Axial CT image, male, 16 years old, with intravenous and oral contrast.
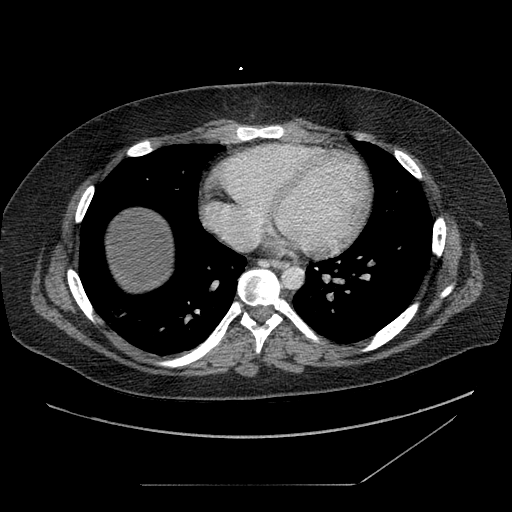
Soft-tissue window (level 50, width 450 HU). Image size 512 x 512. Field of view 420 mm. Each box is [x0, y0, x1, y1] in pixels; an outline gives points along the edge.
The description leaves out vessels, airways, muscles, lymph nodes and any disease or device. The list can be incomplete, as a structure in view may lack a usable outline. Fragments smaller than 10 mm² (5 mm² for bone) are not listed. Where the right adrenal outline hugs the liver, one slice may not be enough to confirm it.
On this slice:
Vertebral canal: outline 259,306 266,306 270,310 268,318 261,322 254,318 252,315 252,310. Right lung: outline 173,144 218,144 222,147 201,171 197,188 197,217 209,234 243,256 246,262 236,280 231,304 209,334 189,349 159,355 129,342 95,310 80,278 80,228 96,188 120,162 with a hole 130,205 145,205 161,213 172,227 176,245 173,275 165,284 142,296 129,296 118,289 109,274 103,252 105,226 118,211 with a hole 214,279 218,279 220,284 211,292 208,288 with a hole 197,307 200,313 195,315 193,310 with a hole 187,313 194,317 185,324 183,318. The left lung is at outline 354,141 368,142 384,150 419,183 431,215 431,253 419,287 397,316 372,335 339,343 311,327 298,314 292,300 306,282 307,268 311,264 337,258 347,250 372,213 376,198 374,179 with a hole 372,258 376,264 368,268 365,264 with a hole 365,272 371,275 368,282 358,278 with a hole 322,273 343,277 346,282 342,285 324,284 with a hole 329,291 334,293 331,302 325,298. Heart at outline 282,139 341,144 363,158 373,183 373,205 362,231 343,251 313,261 245,257 202,227 199,180 206,164 221,151 237,144. Esophagus: [273, 261, 286, 267]. The liver is at outline 131,207 148,208 163,219 173,241 175,259 170,273 160,284 142,291 127,292 110,270 104,239 112,221. The bone is at outline 70,270 77,275 85,295 91,305 91,317 87,316 82,310 70,289 68,283 68,272; outline 89,187 93,188 93,193 83,216 78,221 76,219 76,211 82,196; outline 142,142 147,142 149,144 150,150 148,152 141,155 131,155 128,152 133,146; outline 234,303 237,303 239,305 240,311 229,322 223,336 212,348 199,358 184,365 174,366 169,364 170,362 181,358 197,349 214,332; outline 271,126 280,127 283,133 278,137 263,137 258,135 250,139 241,139 237,133 237,130 239,128 254,128 259,130; outline 258,269 268,270 271,272 279,285 278,297 288,305 310,330 314,338 307,336 288,316 272,304 252,304 252,302 257,297 255,290 258,284 258,280 254,276 251,277 245,285 245,299 241,298 238,293 238,283 240,278 246,272; outline 244,314 246,314 255,323 252,328 253,329 266,329 268,327 266,322 267,320 275,314 277,314 281,318 281,320 267,335 259,351 256,350 256,340 252,330 241,322; outline 413,305 417,307 415,312 408,322 394,336 375,348 367,348 380,330; outline 397,151 405,154 415,163 421,175 419,177 411,173 398,160 396,157; outline 439,219 441,219 445,225 445,240 443,249 440,254 436,253 432,248 434,225; [442, 287, 450, 295]. Body surface (skin): outline 250,82 327,82 390,92 432,109 467,139 495,176 510,222 510,290 499,332 490,344 400,379 374,385 309,395 204,402 149,399 102,387 28,349 16,339 1,289 1,221 10,198 42,156 75,128 123,104 187,88.